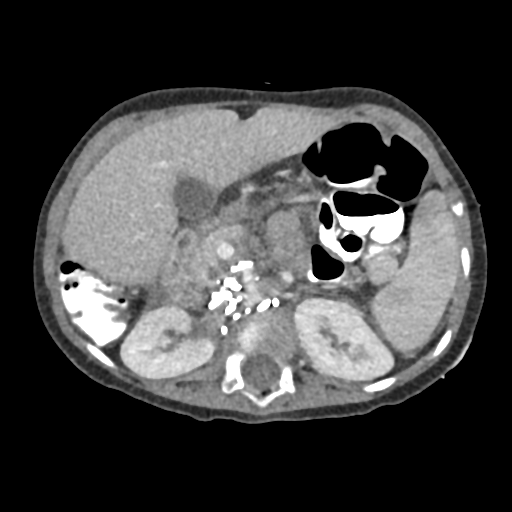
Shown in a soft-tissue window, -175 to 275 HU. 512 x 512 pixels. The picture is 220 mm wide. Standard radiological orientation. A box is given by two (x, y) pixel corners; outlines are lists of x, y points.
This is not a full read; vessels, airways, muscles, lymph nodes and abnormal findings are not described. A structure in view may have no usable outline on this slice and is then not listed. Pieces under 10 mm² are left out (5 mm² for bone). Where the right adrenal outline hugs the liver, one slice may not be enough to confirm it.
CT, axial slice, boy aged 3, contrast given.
On this slice:
[{"structure": "large intestine", "location": ["outline (66, 256) (71, 256) (86, 270) (125, 287) (131, 316) (126, 330) (114, 342) (103, 347) (95, 344) (69, 319) (62, 301) (58, 276) (59, 263)", "outline (349, 121) (381, 125) (408, 138) (422, 150) (430, 165) (431, 179) (417, 199) (404, 203) (376, 191) (326, 185) (300, 166) (300, 155) (307, 146) (329, 128)", "outline (398, 238) (401, 238) (405, 242) (404, 252) (400, 257) (396, 257) (389, 253) (382, 253) (373, 256) (367, 265) (364, 265) (360, 260) (369, 242) (373, 242) (380, 245) (389, 245) (392, 244)"]},
{"structure": "liver", "location": ["outline (265, 107) (325, 116) (335, 121) (298, 151) (263, 163) (219, 188) (193, 173) (178, 175) (169, 194) (176, 220) (175, 231) (150, 283) (138, 286) (113, 281) (76, 261) (63, 239) (66, 215) (86, 177) (113, 146) (140, 128) (171, 116) (229, 109) (243, 121)"]},
{"structure": "right kidney", "location": ["outline (168, 306) (183, 310) (188, 316) (179, 325) (165, 329) (161, 333) (160, 347) (163, 350) (170, 350) (189, 340) (207, 339) (213, 345) (212, 354) (199, 366) (179, 375) (166, 378) (139, 375) (123, 362) (120, 354) (121, 345) (143, 314) (155, 308)"]},
{"structure": "duodenum", "location": ["outline (241, 197) (245, 199) (248, 207) (246, 220) (225, 223) (211, 229) (189, 253) (187, 272) (203, 287) (204, 300) (202, 304) (189, 309) (171, 302) (164, 293) (159, 280) (159, 272) (174, 236) (182, 228) (209, 217) (223, 205)"]},
{"structure": "gallbladder", "location": ["outline (183, 175) (193, 175) (201, 178) (210, 184) (215, 190) (216, 201) (213, 208) (200, 218) (185, 218) (181, 216) (173, 207) (171, 200) (172, 185) (176, 179)"]},
{"structure": "pancreas", "location": ["outline (227, 224) (242, 226) (244, 228) (243, 235) (234, 242) (224, 240) (217, 245) (216, 253) (219, 261) (219, 267) (211, 275) (202, 278) (196, 278) (192, 276) (188, 269) (188, 263) (194, 248) (210, 232)"]},
{"structure": "spinal canal", "location": ["outline (256, 352) (267, 352) (271, 354) (275, 357) (280, 365) (281, 371) (279, 379) (272, 386) (265, 389) (258, 389) (249, 385) (244, 380) (241, 373) (241, 367) (243, 362) (250, 355)"]},
{"structure": "small intestine", "location": ["outline (336, 188) (364, 190) (397, 202) (402, 209) (403, 226) (391, 243) (372, 240) (365, 243) (361, 254) (350, 264) (351, 287) (334, 284) (314, 287) (297, 279) (270, 252) (264, 240) (263, 224) (276, 210) (311, 204)"]},
{"structure": "left kidney", "location": ["outline (311, 297) (325, 297) (349, 304) (391, 352) (394, 359) (392, 367) (377, 377) (364, 380) (343, 379) (316, 369) (294, 324) (297, 306)"]},
{"structure": "spleen", "location": ["outline (430, 191) (438, 191) (444, 196) (457, 225) (458, 270) (445, 309) (430, 337) (419, 348) (402, 352) (389, 344) (376, 326) (370, 302) (380, 286) (370, 278) (368, 268) (378, 256) (391, 256) (400, 265) (404, 262) (410, 246) (412, 220) (422, 196)"]},
{"structure": "bones", "location": ["outline (88, 344) (96, 347) (109, 359) (113, 365) (110, 366) (97, 358) (88, 349)", "outline (237, 352) (243, 354) (244, 356) (240, 361) (239, 366) (240, 375) (244, 385) (240, 389) (225, 392) (222, 389) (222, 387) (226, 376) (226, 361) (229, 356)", "(240, 323)-(257, 347)", "outline (285, 367) (288, 367) (291, 371) (291, 380) (294, 387) (294, 390) (292, 392) (285, 391) (274, 397) (265, 405) (259, 405) (245, 393) (246, 392) (251, 394) (258, 401) (261, 401) (273, 392) (276, 392) (280, 389) (279, 381) (281, 378) (282, 371)", "(364, 378)-(395, 391)", "(433, 330)-(451, 355)", "(461, 248)-(469, 275)"]},
{"structure": "skin surface", "location": ["outline (190, 86) (259, 90) (340, 86) (370, 88) (397, 98) (431, 127) (474, 193) (483, 223) (487, 258) (485, 293) (473, 336) (463, 356) (448, 372) (405, 400) (365, 413) (248, 423) (197, 419) (156, 407) (99, 383) (63, 353) (42, 320) (33, 283) (36, 229) (46, 194) (74, 146) (108, 110) (146, 92)"]}]